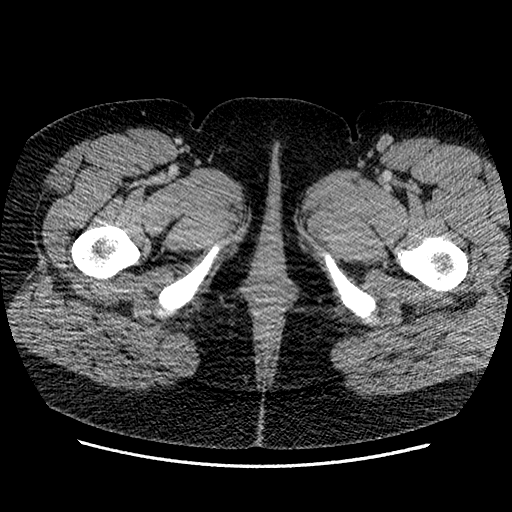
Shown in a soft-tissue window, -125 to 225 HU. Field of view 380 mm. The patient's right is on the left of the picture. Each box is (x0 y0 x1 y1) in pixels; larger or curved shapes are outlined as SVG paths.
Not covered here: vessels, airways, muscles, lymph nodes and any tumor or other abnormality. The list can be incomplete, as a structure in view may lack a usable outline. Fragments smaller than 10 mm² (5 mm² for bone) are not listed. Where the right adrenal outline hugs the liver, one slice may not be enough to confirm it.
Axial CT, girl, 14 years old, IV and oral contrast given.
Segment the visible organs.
Right proximal femur at outline M103 227L116 228L127 234L135 243L140 256L132 266L119 269L109 277L97 278L82 272L74 264L71 250L74 241L83 232L92 228Z. The left proximal femur is at outline M436 238L452 243L467 259L464 279L456 287L448 291L434 289L425 285L405 271L399 260L402 252L413 250L426 240Z. Other bones: outline M214 246H216L218 249L217 253L213 257L207 272L197 286L191 298L172 311H167L159 299V296L163 289L186 276L201 263Z; outline M327 255H329L337 268L350 283L374 300V308L367 317H362L357 314L343 302L341 294L333 280L329 268L326 265Z. The outer skin contour is at outline M242 97L304 100L350 121L379 102H422L460 112L476 127L495 167L510 217V294L491 355L472 391L451 417L396 437L332 449H191L139 441L90 427L57 412L39 391L12 333L1 293L0 272L1 218L14 173L30 138L51 122L98 104L162 98L179 102L197 116H202L227 100Z.